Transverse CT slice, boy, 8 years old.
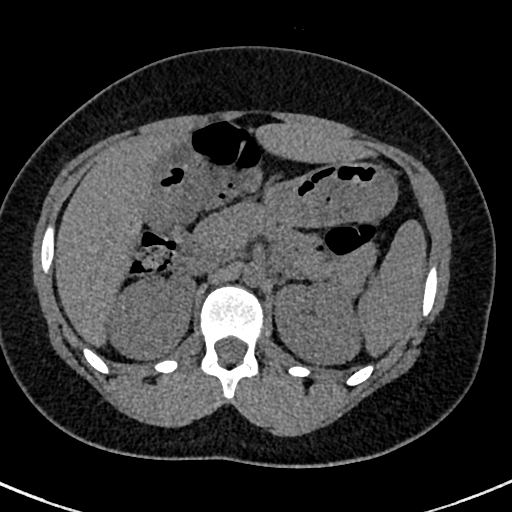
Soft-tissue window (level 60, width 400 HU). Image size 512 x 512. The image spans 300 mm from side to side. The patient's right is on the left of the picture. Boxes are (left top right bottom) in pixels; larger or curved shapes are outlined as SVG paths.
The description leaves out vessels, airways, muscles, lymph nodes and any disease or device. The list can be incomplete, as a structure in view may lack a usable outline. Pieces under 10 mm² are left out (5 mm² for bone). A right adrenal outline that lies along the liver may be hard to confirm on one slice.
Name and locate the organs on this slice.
| Organ or tissue | Where |
|---|---|
| Vertebral canal | (215 336 246 363) |
| Liver | outline M168 130L181 132V135L151 165L146 204L106 317L103 343L94 345L68 316L57 284V238L62 219L83 178L103 154L120 144Z; outline M286 122L303 123L330 130L358 142L373 153L362 157L320 162L270 151L259 140L257 130L264 125Z; area 54.5 cm² |
| Gallbladder | (152 156 168 177) |
| Spleen | outline M412 218L421 226L426 244L419 306L412 322L397 341L380 355L374 356L366 346L359 301L376 277L397 230L404 221Z; area 19.7 cm² |
| Stomach | outline M358 162L372 163L385 169L398 187L393 207L373 222L345 221L315 227L294 225L279 218L264 200L265 192L274 184L326 166Z; area 22.7 cm² |
| Pancreas | outline M243 202L262 204L278 221L298 231L318 233L311 247L324 261L348 256L372 243L377 250L376 260L356 298H350L330 281L306 276L265 236H253L234 249L204 245L194 238L193 232L204 218Z; area 21.3 cm² |
| Duodenum | outline M189 236L196 244L201 246V248L192 257L189 263L187 273L185 274L175 272L173 269L180 246L184 240Z; area 2.0 cm² |
| Small bowel | outline M186 132L189 133V146L201 162L235 171L261 168L263 179L255 192L239 193L223 205L206 209L188 225L176 223L162 231L157 230L144 222L152 180L164 176L170 170V162L164 152Z; outline M270 247H272L280 254L303 277H295L279 271L271 260Z; area 20.8 cm² |
| Large bowel | (123 226 188 278); outline M219 120H229L246 128L254 135L262 152V158L258 165L250 169L230 168L210 163L198 156L191 144V133L204 124Z; (314 224 377 258); area 21.7 cm² |
| Right kidney | outline M175 275L191 278L196 284L189 324L181 339L171 351L158 359L140 360L122 354L111 343L108 334L110 315L119 295L145 277Z; area 20.1 cm² |
| Left kidney | outline M316 282H324L339 289L351 304L359 322L361 346L352 358L342 364L322 365L298 357L282 341L277 330L274 298L278 289L286 284Z; area 20.2 cm² |
| Bone | (41 228 53 270); (84 349 107 373); (155 360 176 372); outline M223 287L240 288L251 294L257 300L262 314L261 326L253 350L257 372L249 377L240 378L230 398L224 395L219 378L202 369V361L206 355L205 337L201 327L202 308L207 297Z with a hole M227 335H235L249 346L243 363L229 371L217 364V356L213 348L215 341Z; (289 366 308 376); (347 366 372 385); (423 268 436 315) |
| Body surface (skin) | outline M224 46H273L314 52L358 66L394 84L421 104L449 134L466 159L485 198L495 238V281L479 368L469 389L447 416L417 439L389 453L344 465L304 469L219 459H148L112 453L79 441L50 422L30 402L1 358L0 204L23 165L68 116L116 80L175 54Z |